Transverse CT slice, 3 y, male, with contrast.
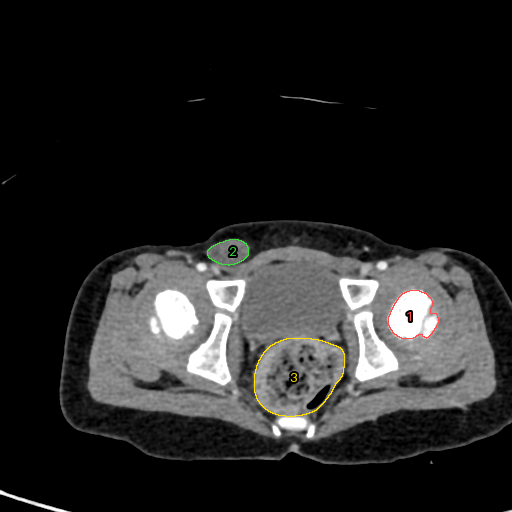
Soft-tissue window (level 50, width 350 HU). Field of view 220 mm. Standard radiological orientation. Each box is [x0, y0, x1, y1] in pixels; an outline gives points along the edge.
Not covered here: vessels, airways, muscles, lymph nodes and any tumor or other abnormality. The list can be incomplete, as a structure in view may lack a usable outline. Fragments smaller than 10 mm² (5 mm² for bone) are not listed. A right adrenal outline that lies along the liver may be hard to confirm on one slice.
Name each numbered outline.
1: left femoral head
2: gonad (testis)
3: rectum
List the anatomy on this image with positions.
Urinary bladder at outline 293,262 319,264 334,274 347,305 344,317 335,328 322,335 249,337 242,320 246,292 254,273 264,266. Rectum at outline 286,338 322,340 340,347 344,353 343,373 331,393 316,410 302,415 272,413 259,403 254,392 254,373 258,360 270,345. Gonad (testis): [207, 239, 248, 265]. Right femoral head at [149, 290, 198, 339]. Left femoral head at [388, 290, 438, 338]. Other bones: outline 218,314 224,314 230,319 225,341 225,360 229,378 224,383 219,383 194,373 188,368 191,355 209,338; [207, 280, 244, 310]; [280, 418, 305, 427]; [308, 426, 313, 435]; [340, 279, 377, 308]; outline 360,312 368,312 371,315 373,330 376,336 391,352 397,362 397,366 394,369 363,380 359,379 356,375 360,356 360,344 354,319. The skin surface is at outline 260,220 342,224 405,246 459,250 483,262 510,290 510,427 456,449 390,463 357,466 328,465 300,457 171,461 152,457 119,441 74,427 60,404 60,371 72,305 88,274 104,259 122,250 144,245 186,244 233,224.